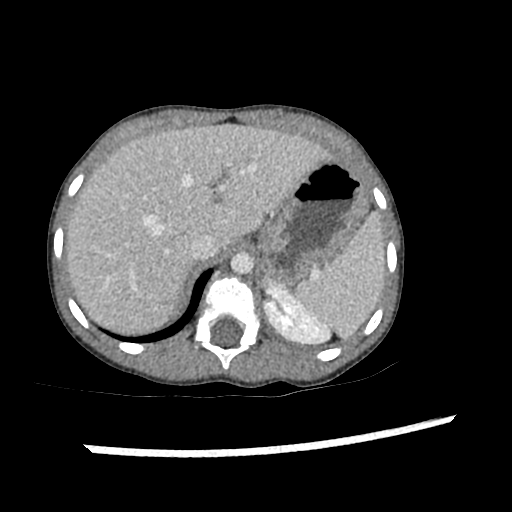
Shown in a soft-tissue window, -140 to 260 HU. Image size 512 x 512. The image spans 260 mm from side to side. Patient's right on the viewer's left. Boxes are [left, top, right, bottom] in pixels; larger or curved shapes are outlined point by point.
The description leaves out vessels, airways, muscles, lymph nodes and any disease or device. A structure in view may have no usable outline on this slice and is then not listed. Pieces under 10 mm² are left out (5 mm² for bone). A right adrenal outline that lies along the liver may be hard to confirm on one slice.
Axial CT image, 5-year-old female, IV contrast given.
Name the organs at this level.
Spinal canal, right lung, liver, spleen, stomach, right adrenal gland and left kidney.
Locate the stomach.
Outline 329,159 341,160 358,173 369,194 371,206 339,256 321,267 313,267 306,277 288,287 264,272 262,250 266,234 276,211 301,179.
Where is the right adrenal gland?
Outline 188,276 189,277 187,280 183,306 181,310 179,308 177,312 173,314 178,297.
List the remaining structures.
- Spinal canal: [210, 318, 242, 346]
- Right lung: outline 206,272 209,272 209,274 201,290 197,306 182,327 174,333 166,337 162,337 160,339 156,339 153,341 142,340 141,338 145,336 161,332 173,326 186,313 190,305 192,295 194,293 194,287 198,279
- Liver: outline 222,123 245,124 301,136 331,157 308,170 258,228 195,265 185,277 172,313 164,324 140,334 122,334 103,327 81,305 68,262 68,225 82,186 101,161 134,138 169,128
- Spleen: outline 374,210 380,216 384,247 382,291 360,326 348,337 341,338 305,306 296,295 295,288 305,279 315,279 325,266 339,258
- Left kidney: outline 270,280 274,280 288,289 309,312 330,329 331,333 326,341 316,344 297,343 284,338 274,329 264,312 264,297
- Bones: [54, 228, 63, 257]; [68, 175, 83, 195]; [69, 299, 88, 327]; [119, 342, 143, 354]; outline 226,278 234,278 249,289 253,302 253,313 259,325 255,335 255,342 236,354 225,368 221,360 212,351 203,346 201,341 196,339 196,335 200,318 205,310 212,305 206,301 210,287 215,281 with a hole 221,313 230,313 245,324 244,333 240,340 241,345 238,348 224,350 209,342 209,321; [317, 348, 340, 361]; [364, 309, 382, 334]; [373, 188, 386, 208]; [387, 242, 396, 271]
- Skin surface: outline 258,104 303,108 333,121 356,139 383,176 395,202 403,235 401,294 387,333 357,364 332,381 314,388 281,384 259,388 218,383 170,385 127,373 102,361 84,348 65,327 56,310 48,279 49,221 69,171 104,131 141,110 165,105 233,108